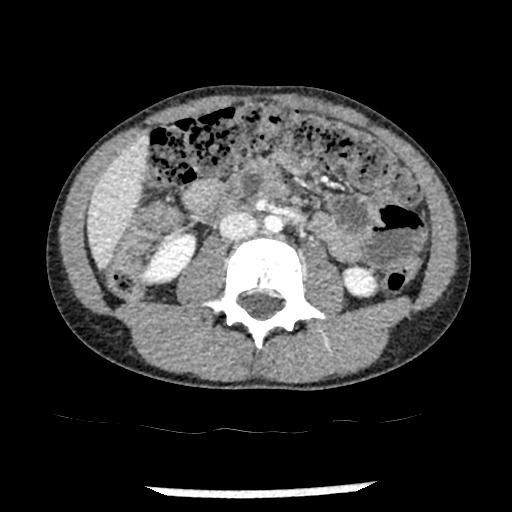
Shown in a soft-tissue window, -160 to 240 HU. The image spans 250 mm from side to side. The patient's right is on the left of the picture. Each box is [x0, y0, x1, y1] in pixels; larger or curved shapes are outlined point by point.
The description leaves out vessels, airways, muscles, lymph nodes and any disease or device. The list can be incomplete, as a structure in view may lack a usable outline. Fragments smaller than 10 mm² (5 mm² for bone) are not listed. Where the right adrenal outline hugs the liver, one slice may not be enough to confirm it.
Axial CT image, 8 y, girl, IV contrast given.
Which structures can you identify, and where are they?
- Liver: outline 146,136 149,138 148,149 139,201 106,265 100,270 95,262 87,233 92,192 110,163 129,144
- Small intestine: outline 272,149 281,150 302,161 316,161 319,175 313,179 314,185 309,185 305,179 283,170 282,181 292,190 287,197 256,199 237,207 213,224 186,211 181,196 194,182 206,178 225,180 251,160; outline 386,188 393,190 398,206 415,211 422,219 427,233 423,253 403,265 382,270 364,263 337,260 310,228 311,216 325,213 325,203 331,198 357,193 373,195
- Large intestine: outline 156,200 178,207 183,216 183,223 163,237 143,270 138,274 137,281 144,286 144,294 139,299 127,301 109,289 105,282 106,270 134,216; outline 251,102 310,112 375,137 390,148 416,178 422,191 421,203 416,207 401,205 391,186 366,193 343,175 321,171 317,159 302,159 279,147 270,147 241,164 233,165 224,178 205,176 184,188 146,188 151,129 209,110; outline 417,257 420,258 421,264 415,277 409,280 404,285 401,292 398,294 389,296 384,295 382,292 382,280 387,271 391,268 402,268
- Right kidney: outline 185,232 193,233 197,239 195,251 185,268 174,279 167,283 144,285 140,281 139,276 146,269 157,250 172,238
- Left kidney: outline 350,265 368,267 373,269 377,273 379,277 380,288 376,295 368,298 359,298 352,295 346,289 342,280 341,272 345,267
- Bones: outline 261,238 283,242 295,251 302,267 304,299 324,317 298,319 290,330 274,326 265,333 259,348 245,324 235,321 228,325 222,309 216,311 206,304 220,301 224,296 227,261 237,248 244,242 with a hole 251,287 279,292 286,300 284,312 278,318 264,321 246,314 235,299 239,293
- Skin surface: outline 226,85 306,86 341,94 371,108 401,128 440,169 455,194 467,228 469,280 452,322 417,357 371,379 328,389 210,389 171,383 126,369 92,350 68,326 54,301 46,264 50,220 68,176 102,136 131,116 182,92